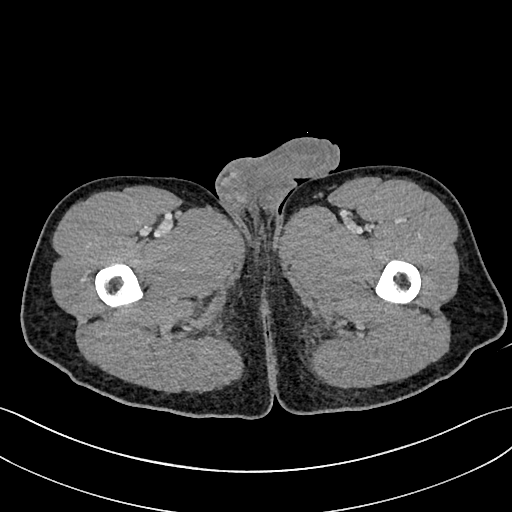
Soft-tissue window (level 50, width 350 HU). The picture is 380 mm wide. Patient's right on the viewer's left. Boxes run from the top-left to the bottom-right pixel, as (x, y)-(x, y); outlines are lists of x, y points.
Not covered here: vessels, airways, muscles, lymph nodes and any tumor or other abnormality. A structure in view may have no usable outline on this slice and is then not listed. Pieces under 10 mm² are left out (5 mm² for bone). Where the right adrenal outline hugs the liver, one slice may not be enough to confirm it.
CT, axial slice, 15 y, male, with contrast.
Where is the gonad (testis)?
Outline (241, 158) (254, 160) (268, 175) (282, 176) (294, 180) (294, 184) (282, 195) (273, 208) (264, 209) (255, 203) (238, 212) (231, 209) (219, 196) (215, 187) (216, 179) (230, 162).
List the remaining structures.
Bones: outline (116, 264) (126, 265) (133, 272) (142, 295) (135, 301) (127, 304) (110, 306) (98, 295) (95, 289) (95, 277) (100, 270); outline (393, 260) (410, 263) (416, 268) (420, 275) (419, 291) (411, 300) (405, 303) (385, 300) (377, 294) (375, 289) (385, 267)
Skin surface: outline (302, 137) (320, 138) (332, 143) (338, 151) (340, 163) (346, 168) (410, 168) (431, 176) (453, 195) (467, 218) (485, 268) (507, 311) (507, 324) (499, 338) (476, 350) (448, 378) (398, 403) (362, 411) (311, 415) (275, 406) (255, 418) (186, 417) (126, 405) (76, 383) (29, 347) (20, 321) (26, 275) (46, 220) (70, 192) (88, 182) (113, 176) (177, 178) (207, 188) (234, 160) (260, 156)